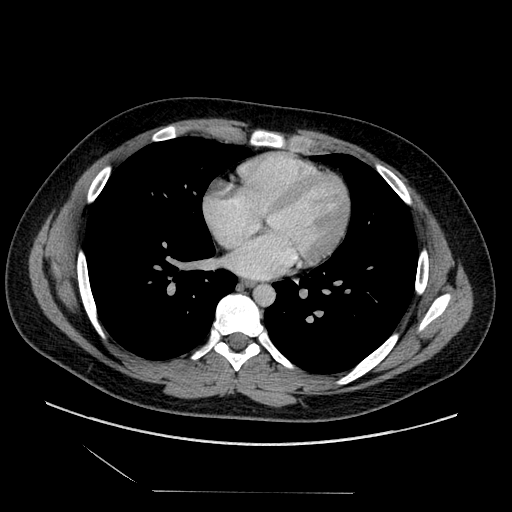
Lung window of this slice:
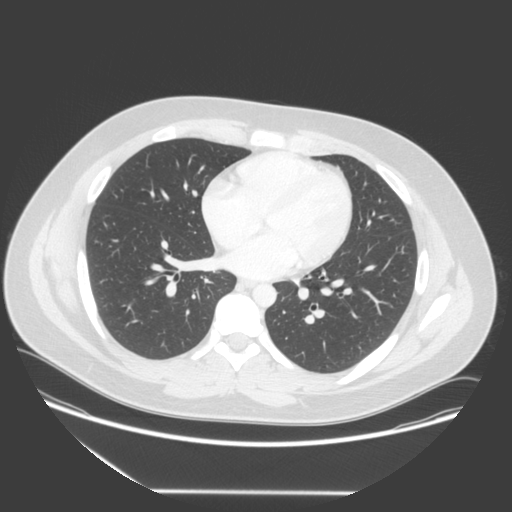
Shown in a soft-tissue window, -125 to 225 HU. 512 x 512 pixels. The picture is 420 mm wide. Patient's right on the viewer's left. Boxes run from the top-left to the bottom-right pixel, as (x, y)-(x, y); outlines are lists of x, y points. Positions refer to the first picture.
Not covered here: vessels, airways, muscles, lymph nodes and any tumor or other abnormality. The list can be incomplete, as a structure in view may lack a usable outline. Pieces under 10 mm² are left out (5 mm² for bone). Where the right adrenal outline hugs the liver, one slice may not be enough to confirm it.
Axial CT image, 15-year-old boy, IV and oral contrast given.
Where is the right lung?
Outline (175, 138) (202, 138) (250, 151) (246, 157) (217, 174) (201, 196) (201, 214) (211, 237) (213, 254) (189, 261) (167, 254) (163, 258) (179, 273) (226, 270) (236, 281) (234, 287) (215, 304) (209, 330) (194, 347) (174, 357) (148, 359) (121, 345) (98, 314) (86, 259) (86, 227) (96, 199) (116, 169) (149, 144) with a hole (162, 241) (168, 243) (167, 248) (161, 246) with a hole (154, 263) (164, 270) (154, 270) (151, 267) with a hole (167, 275) (172, 275) (176, 282) (176, 292) (172, 296) (165, 292) (169, 281).
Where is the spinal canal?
At (228, 332)-(247, 349).
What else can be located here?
Left lung: outline (328, 154) (346, 154) (366, 164) (399, 197) (411, 219) (417, 245) (417, 264) (411, 298) (387, 338) (354, 365) (333, 373) (317, 373) (291, 361) (274, 344) (264, 313) (276, 300) (276, 282) (290, 280) (299, 288) (299, 298) (306, 299) (308, 289) (301, 287) (300, 281) (326, 262) (348, 233) (352, 219) (352, 195) (341, 170) (317, 159) with a hole (335, 279) (342, 279) (344, 283) (333, 288) (331, 283) with a hole (323, 287) (329, 287) (332, 292) (325, 296) (320, 291) with a hole (346, 287) (352, 289) (350, 294) (343, 292) with a hole (366, 291) (378, 301) (377, 304) (365, 293) with a hole (316, 308) (324, 311) (323, 316) (307, 324) (304, 318)
Heart: outline (271, 150) (296, 154) (336, 172) (347, 186) (350, 213) (343, 239) (319, 265) (295, 275) (259, 280) (237, 273) (225, 264) (204, 219) (202, 206) (207, 188) (219, 174) (246, 158)
Esophagus: (243, 279)-(257, 287)
Bones: outline (80, 253) (84, 258) (89, 289) (95, 307) (95, 320) (101, 333) (90, 319) (82, 300) (77, 273) (78, 257); outline (109, 166) (111, 166) (110, 171) (102, 188) (92, 201) (88, 201) (88, 193) (92, 182) (104, 168); (152, 127)-(174, 139); outline (230, 295) (245, 296) (255, 305) (259, 315) (259, 324) (262, 327) (260, 332) (266, 335) (271, 345) (289, 362) (290, 367) (274, 358) (259, 339) (259, 334) (248, 335) (241, 331) (223, 334) (218, 329) (216, 330) (218, 334) (217, 342) (224, 343) (231, 353) (244, 354) (246, 348) (252, 343) (258, 346) (259, 351) (249, 357) (239, 369) (236, 370) (213, 347) (195, 359) (192, 357) (209, 342) (212, 331) (216, 329) (214, 324) (217, 320) (218, 305) (222, 299); (252, 132)-(282, 147); outline (393, 336) (397, 337) (394, 344) (387, 354) (378, 363) (350, 381) (344, 383) (339, 382) (351, 373) (364, 359) (377, 350); outline (377, 162) (384, 166) (402, 183) (409, 196) (410, 200) (408, 203) (395, 191) (376, 168); (416, 250)-(428, 292); outline (445, 295) (448, 295) (449, 299) (443, 311) (420, 329) (420, 325) (433, 303) (438, 298)
Skin surface: outline (188, 96) (242, 100) (347, 116) (389, 130) (430, 156) (451, 179) (467, 204) (485, 242) (493, 269) (493, 315) (485, 337) (469, 361) (443, 381) (380, 411) (333, 423) (295, 425) (199, 419) (141, 409) (98, 391) (32, 348) (12, 321) (3, 283) (10, 243) (28, 204) (60, 161) (99, 125) (141, 104)